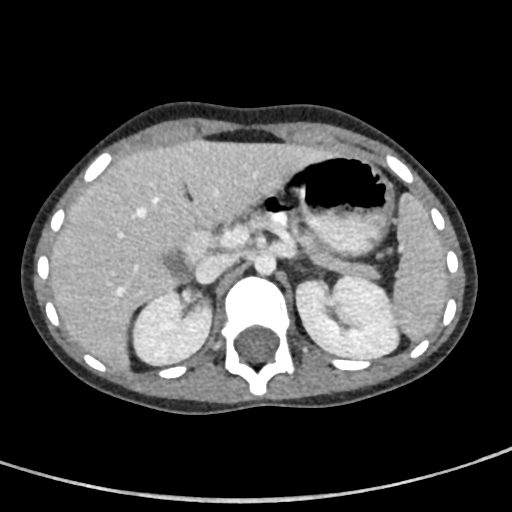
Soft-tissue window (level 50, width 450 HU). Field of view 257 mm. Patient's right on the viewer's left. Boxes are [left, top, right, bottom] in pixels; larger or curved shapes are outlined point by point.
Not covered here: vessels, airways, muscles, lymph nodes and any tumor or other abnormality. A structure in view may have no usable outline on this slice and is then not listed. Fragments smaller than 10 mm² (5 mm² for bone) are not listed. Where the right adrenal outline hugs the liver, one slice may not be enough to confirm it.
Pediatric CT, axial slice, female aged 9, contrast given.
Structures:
[{"structure": "liver", "location": ["outline 186,141 290,144 333,154 303,165 242,213 215,225 195,229 179,246 163,250 159,260 176,284 131,313 126,336 128,367 117,369 86,351 64,325 50,279 52,244 73,203 118,160 141,150"]},
{"structure": "right kidney", "location": ["outline 169,292 174,292 179,297 183,316 200,298 207,297 211,307 209,331 202,345 188,357 168,365 151,365 138,357 133,345 133,329 142,310 150,302"]},
{"structure": "gallbladder", "location": ["[161, 249, 193, 284]"]},
{"structure": "duodenum", "location": ["[181, 229, 214, 263]"]},
{"structure": "spinal canal", "location": ["[235, 325, 278, 362]"]},
{"structure": "pancreas", "location": ["[250, 213, 269, 221]", "outline 307,231 326,249 341,259 348,262 370,264 376,269 381,277 378,279 369,279 352,273 341,273 314,262 299,240 300,234"]},
{"structure": "small intestine", "location": ["outline 272,194 278,194 283,196 298,209 307,227 305,230 296,236 272,220 266,213 261,210 260,204 262,201"]},
{"structure": "stomach", "location": ["outline 339,155 358,156 370,161 386,177 394,194 389,225 382,241 370,252 355,258 338,255 319,241 310,231 299,208 278,190 304,166"]},
{"structure": "left kidney", "location": ["outline 345,275 369,280 385,292 398,333 397,344 390,352 370,359 342,357 322,348 306,331 296,302 298,286 306,280 314,280 330,295 335,283"]},
{"structure": "spleen", "location": ["outline 404,192 419,199 427,210 440,239 447,266 443,311 433,331 417,341 410,339 399,328 392,306 394,283 403,253 397,235 397,218"]},
{"structure": "bones", "location": ["[37, 256, 48, 278]", "[46, 302, 58, 325]", "[51, 210, 64, 231]", "[84, 153, 111, 181]", "[84, 355, 105, 371]", "[159, 366, 185, 378]", "outline 252,277 272,283 283,296 289,321 285,338 293,367 291,373 284,371 274,374 266,382 265,392 260,395 250,391 250,384 246,379 226,368 226,338 222,333 228,321 225,301 229,291 240,280 with a hole 253,324 271,328 280,338 275,361 267,364 257,374 238,361 233,348 233,339 236,335", "[333, 359, 369, 370]", "[387, 156, 412, 182]", "[410, 340, 428, 357]", "[431, 208, 444, 229]", "[443, 299, 456, 324]", "[447, 251, 458, 272]"]},
{"structure": "skin surface", "location": ["outline 171,102 241,107 326,106 366,122 411,154 455,204 475,258 477,290 473,311 461,337 445,358 405,385 352,403 329,407 265,406 210,414 172,413 131,403 88,385 70,372 41,338 24,302 21,266 30,227 51,191 95,144 140,112"]}]